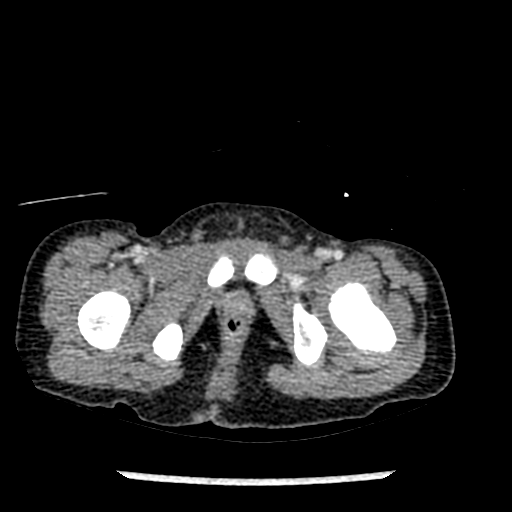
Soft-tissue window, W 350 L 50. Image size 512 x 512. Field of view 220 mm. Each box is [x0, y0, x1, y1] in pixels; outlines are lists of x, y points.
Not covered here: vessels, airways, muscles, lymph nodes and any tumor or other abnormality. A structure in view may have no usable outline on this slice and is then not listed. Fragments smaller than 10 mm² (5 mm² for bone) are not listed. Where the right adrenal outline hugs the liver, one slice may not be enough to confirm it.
Transverse CT slice, male under 2 years old, IV contrast given.
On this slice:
The rectum is at outline 229,317 242,318 248,324 245,341 241,346 229,345 225,343 222,339 222,325 224,320; 1.2 cm². The prostate is at [224, 295, 250, 316]. Right proximal femur: outline 105,291 123,296 130,305 130,314 119,341 109,349 100,349 90,344 83,337 78,326 77,317 80,308 88,299 97,293; 4.3 cm². The left proximal femur is at outline 348,282 361,283 372,302 388,319 396,335 396,341 389,350 357,349 332,322 327,306 330,297; 5.8 cm². The other bones are at outline 171,323 176,324 180,328 182,333 182,343 176,357 171,360 166,360 155,353 153,342 157,335 167,325; [208, 257, 233, 286]; outline 256,254 261,254 267,257 276,269 275,277 267,284 258,283 248,278 245,274 245,269 248,262; outline 295,304 299,304 308,314 313,315 321,324 327,335 318,358 309,365 300,361 294,351 293,316. The skin surface is at outline 216,202 280,208 331,234 345,238 389,240 424,256 441,279 453,326 454,365 444,387 429,397 393,404 358,419 288,430 162,426 124,409 81,407 58,400 41,390 20,353 16,320 26,267 42,240 66,224 96,218 120,220 142,230 153,231 189,210.